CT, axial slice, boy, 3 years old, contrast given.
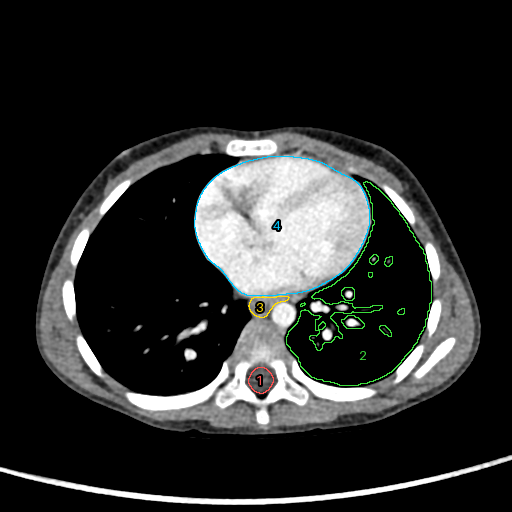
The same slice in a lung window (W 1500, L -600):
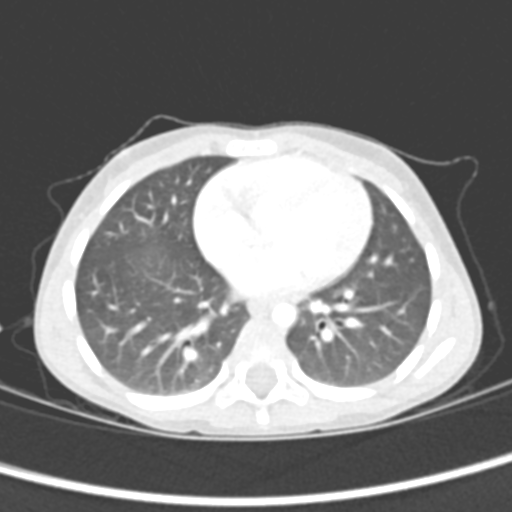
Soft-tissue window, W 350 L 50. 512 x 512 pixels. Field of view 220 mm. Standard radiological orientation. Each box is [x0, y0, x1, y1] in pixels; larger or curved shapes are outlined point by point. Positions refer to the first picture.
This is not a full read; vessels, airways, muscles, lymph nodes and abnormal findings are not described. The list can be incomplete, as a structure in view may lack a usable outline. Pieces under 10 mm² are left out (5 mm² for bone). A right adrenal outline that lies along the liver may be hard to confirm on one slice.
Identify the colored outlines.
1: spinal canal
2: left lung
3: esophagus
4: heart
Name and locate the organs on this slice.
Spinal canal: [248, 367, 273, 393]
Right lung: outline 195,156 228,156 233,159 199,190 191,226 201,255 229,287 219,313 225,316 231,304 242,302 249,315 212,379 204,384 196,379 189,388 178,391 153,393 135,389 115,377 92,350 76,309 76,274 91,236 127,190 153,172 with a hole 205,299 210,300 216,316 204,334 187,342 198,350 200,357 189,363 180,376 177,371 183,362 182,345 174,348 158,366 159,359 173,341 158,342 157,338 163,333 173,336 206,315 209,311 197,306 with a hole 140,321 146,324 126,339 127,333
Left lung: outline 365,181 391,201 423,249 431,281 431,302 417,342 391,372 367,383 339,385 311,377 286,344 286,336 297,322 300,311 308,310 321,316 315,320 316,330 322,321 325,323 316,336 309,337 319,350 324,342 330,342 335,336 342,337 330,318 334,312 370,312 382,307 354,308 351,303 329,304 311,297 344,276 368,241 374,221 370,197 363,184 with a hole 345,287 354,290 351,300 346,300 341,294 with a hole 348,315 357,317 364,325 347,328 341,320
Heart: outline 267,156 316,160 355,180 367,200 369,226 350,264 325,283 297,293 246,295 238,291 203,252 194,227 195,211 200,194 216,175 242,162
Esophagus: [248, 296, 289, 317]
Bones: [62, 281, 75, 318]; [71, 230, 85, 264]; [77, 337, 100, 374]; outline 125,181 129,181 127,187 107,210 101,213 100,208 104,201 120,184; outline 224,363 227,365 227,376 215,387 207,398 193,405 175,409 151,410 136,405 127,396 129,393 132,393 148,396 170,397 195,392 210,384 218,376; outline 275,360 280,360 283,363 287,376 307,393 307,398 302,405 285,397 281,397 269,403 267,407 267,420 265,422 259,422 252,412 254,406 248,400 236,398 224,407 216,403 218,394 224,392 234,379 236,367 244,362 249,364 245,372 245,385 256,398 260,400 266,398 278,382 276,371 271,365; [227, 140, 276, 155]; outline 294,361 296,362 303,374 315,382 336,388 366,388 372,390 373,393 361,399 345,401 336,401 316,395 303,382 294,376 292,372 292,363; outline 384,187 387,187 395,192 410,209 414,217 414,221 412,223 402,213 386,192; [396, 346, 423, 381]; outline 449,338 454,339 453,345 449,351 422,376 417,377 415,373 428,360 436,348 442,342; [426, 244, 439, 278]; [428, 300, 440, 334]
Skin surface: outline 200,126 236,129 320,127 367,140 397,157 415,176 433,204 475,297 480,322 479,341 462,374 433,397 374,423 354,429 316,431 271,439 217,438 161,429 100,405 65,384 42,357 35,331 38,295 60,230 89,184 119,154 151,138